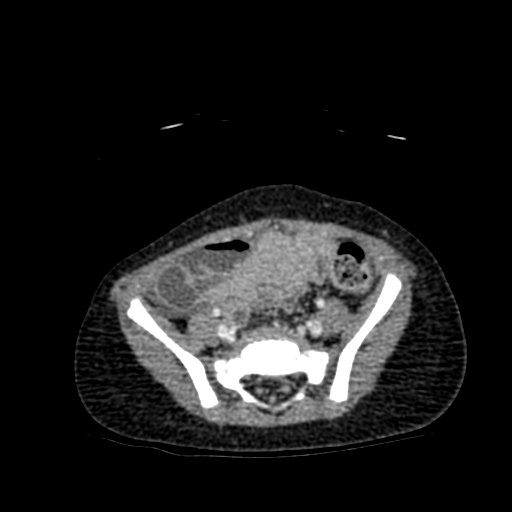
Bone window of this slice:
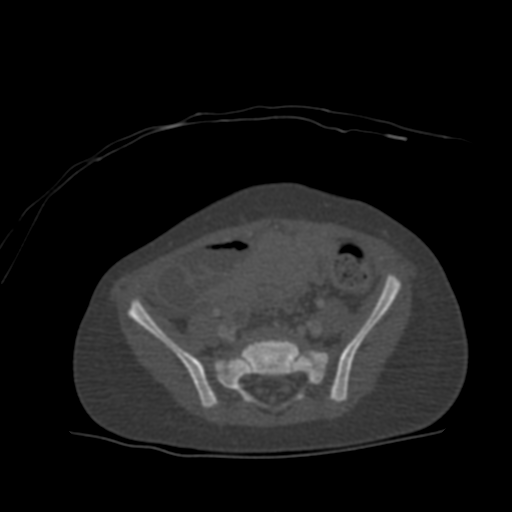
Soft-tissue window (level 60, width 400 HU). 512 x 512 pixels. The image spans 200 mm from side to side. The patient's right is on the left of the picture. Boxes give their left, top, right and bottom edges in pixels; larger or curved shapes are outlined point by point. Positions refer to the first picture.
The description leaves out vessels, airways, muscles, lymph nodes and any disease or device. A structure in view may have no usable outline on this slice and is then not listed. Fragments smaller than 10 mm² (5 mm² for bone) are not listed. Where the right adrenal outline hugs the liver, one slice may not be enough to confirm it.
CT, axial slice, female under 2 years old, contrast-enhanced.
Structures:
- Small bowel: outline (274, 226) (316, 231) (335, 238) (323, 283) (312, 283) (296, 301) (291, 314) (281, 309) (268, 312) (254, 310) (248, 323) (237, 327) (217, 306) (180, 314) (165, 307) (157, 298) (154, 278) (169, 261) (200, 246)
- Large bowel: left=328, top=238, right=374, bottom=295
- Bone: outline (135, 298) (140, 301) (152, 319) (169, 338) (182, 349) (198, 359) (202, 364) (206, 379) (218, 402) (215, 405) (204, 407) (201, 404) (194, 383) (181, 360) (162, 341) (128, 315) (127, 312) (130, 303); outline (263, 339) (286, 339) (295, 343) (301, 354) (313, 350) (325, 352) (328, 356) (324, 375) (319, 383) (311, 383) (304, 371) (278, 375) (250, 373) (238, 380) (244, 391) (256, 401) (267, 405) (280, 404) (300, 392) (303, 394) (303, 397) (295, 402) (295, 406) (289, 405) (277, 412) (275, 417) (272, 417) (268, 408) (259, 406) (254, 401) (247, 402) (236, 390) (225, 387) (218, 380) (214, 368) (217, 360) (228, 361) (238, 357) (248, 344); outline (388, 274) (393, 274) (399, 280) (401, 284) (400, 289) (389, 308) (368, 332) (356, 350) (349, 372) (347, 397) (339, 402) (334, 401) (329, 397) (330, 388) (336, 374) (340, 354) (371, 313)
- Body surface (skin): outline (282, 182) (301, 184) (369, 204) (412, 232) (433, 253) (456, 298) (467, 340) (465, 378) (451, 406) (431, 424) (394, 441) (334, 453) (283, 458) (208, 457) (189, 448) (123, 437) (98, 424) (78, 397) (73, 376) (73, 353) (80, 323) (104, 274) (128, 254) (214, 202) (251, 186)